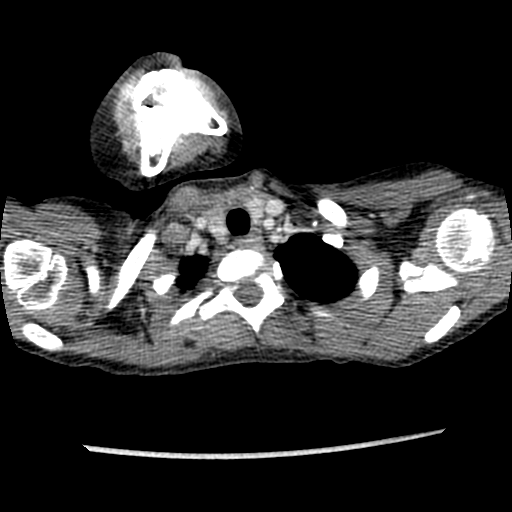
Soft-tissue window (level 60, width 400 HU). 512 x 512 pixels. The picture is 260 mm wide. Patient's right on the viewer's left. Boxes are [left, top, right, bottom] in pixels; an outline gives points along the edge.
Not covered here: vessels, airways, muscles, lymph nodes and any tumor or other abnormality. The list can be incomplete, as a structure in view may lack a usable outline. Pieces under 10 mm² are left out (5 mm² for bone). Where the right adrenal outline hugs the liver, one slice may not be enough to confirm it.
Pediatric CT, axial slice, female aged 10, with intravenous and oral contrast.
Structures:
[{"structure": "vertebral canal", "location": ["[234, 279, 262, 305]"]},
{"structure": "right lung", "location": ["[179, 256, 205, 287]"]},
{"structure": "left lung", "location": ["outline 297,234 312,234 351,263 355,269 355,282 348,293 333,301 315,301 303,297 289,284 274,254 279,246"]},
{"structure": "esophagus", "location": ["[229, 232, 263, 248]"]},
{"structure": "bone", "location": ["outline 19,240 36,242 49,248 52,257 59,255 64,260 67,268 65,279 50,307 27,309 18,300 17,293 6,283 4,254 10,244", "outline 27,324 36,324 47,332 57,337 61,341 60,346 54,349 50,349 38,345 30,340 23,333 23,327", "[87, 266, 99, 291]", "outline 147,235 151,235 153,237 152,251 127,291 112,307 110,307 110,301 118,285 120,271 125,260 138,243", "outline 163,69 176,70 189,85 201,92 224,120 226,130 221,135 212,135 195,132 188,126 181,125 175,131 175,142 165,165 158,173 149,176 141,170 142,149 136,123 136,85 144,74", "[153, 274, 173, 294]", "outline 264,273 267,273 280,288 279,293 283,297 283,302 261,321 257,330 254,329 241,314 227,304 224,305 221,311 206,319 202,319 198,308 190,317 184,318 177,323 172,322 176,312 191,300 208,292 209,295 199,304 202,306 217,296 224,288 233,288 232,295 244,307 251,308 256,306 263,298 264,292 255,280", "[217, 249, 262, 281]", "[272, 262, 281, 279]", "[319, 200, 345, 226]", "[323, 234, 342, 247]", "[360, 267, 377, 298]", "[400, 262, 456, 292]", "outline 452,306 457,307 459,310 459,317 455,323 442,336 436,340 427,341 425,338 426,333 448,312", "outline 464,208 474,210 478,215 486,216 491,227 493,242 488,245 492,249 481,267 468,271 459,271 452,269 443,260 437,250 436,240 437,229 442,222 453,212"]},
{"structure": "body surface (skin)", "location": ["outline 154,53 178,58 212,79 227,95 241,126 242,140 236,162 240,169 264,170 292,182 322,183 346,180 399,164 431,162 493,185 510,210 510,300 495,317 467,337 421,361 400,367 330,361 244,363 174,375 131,376 63,365 26,351 14,337 1,302 1,211 13,202 37,202 58,196 92,198 135,214 145,213 156,204 158,195 154,191 128,189 102,173 90,150 90,126 103,97 131,64"]}]